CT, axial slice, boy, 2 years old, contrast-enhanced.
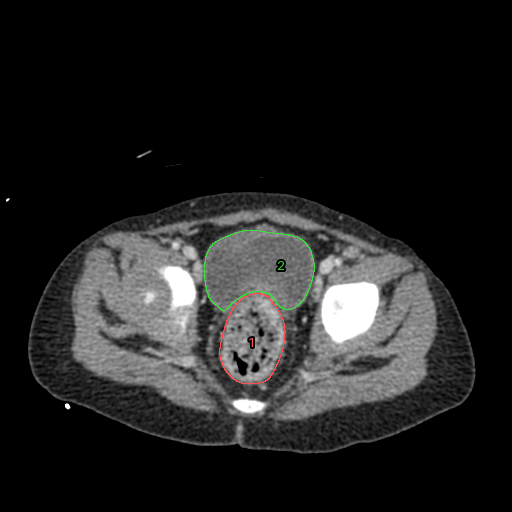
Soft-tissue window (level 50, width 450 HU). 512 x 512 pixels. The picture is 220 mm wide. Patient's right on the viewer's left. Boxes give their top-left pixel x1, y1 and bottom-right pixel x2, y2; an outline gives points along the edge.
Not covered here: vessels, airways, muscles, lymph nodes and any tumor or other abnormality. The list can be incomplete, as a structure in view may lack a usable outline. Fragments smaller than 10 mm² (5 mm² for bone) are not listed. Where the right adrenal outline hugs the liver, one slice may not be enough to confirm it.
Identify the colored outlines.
1: rectum
2: urinary bladder
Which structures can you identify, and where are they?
- Urinary bladder: outline [242, 230, 293, 235, 307, 244, 314, 271, 309, 289, 297, 306, 284, 309, 269, 294, 261, 291, 241, 296, 225, 310, 210, 300, 204, 280, 206, 253, 215, 241]
- Rectum: outline [254, 293, 268, 296, 281, 314, 285, 330, 284, 342, 275, 369, 267, 380, 241, 383, 224, 369, 219, 348, 232, 308, 241, 298]
- Right proximal femur: x1=143 y1=289 x2=156 y2=304
- Other bones: x1=160 y1=266 x2=195 y2=309; x1=233 y1=400 x2=263 y2=412; outline [359, 282, 372, 283, 377, 288, 378, 304, 373, 321, 364, 332, 340, 343, 336, 342, 325, 330, 322, 322, 321, 308, 324, 295, 332, 286]
- Outer skin contour: outline [241, 191, 277, 192, 306, 198, 355, 217, 408, 245, 448, 290, 467, 331, 474, 359, 474, 376, 463, 400, 443, 413, 382, 439, 328, 452, 302, 453, 195, 445, 157, 437, 65, 402, 41, 385, 33, 373, 28, 353, 32, 319, 50, 277, 77, 245, 98, 230, 124, 218, 199, 196]